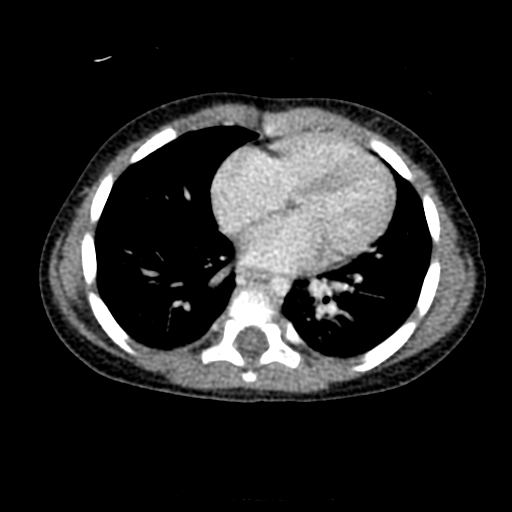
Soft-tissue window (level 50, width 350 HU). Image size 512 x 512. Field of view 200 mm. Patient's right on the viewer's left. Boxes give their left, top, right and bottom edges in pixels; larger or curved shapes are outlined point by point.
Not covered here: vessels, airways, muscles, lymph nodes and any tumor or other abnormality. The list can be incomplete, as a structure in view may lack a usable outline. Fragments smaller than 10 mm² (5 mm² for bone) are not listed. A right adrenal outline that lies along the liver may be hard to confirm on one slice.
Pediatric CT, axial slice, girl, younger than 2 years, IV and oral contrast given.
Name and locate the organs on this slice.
- Spinal canal: outline (245, 327) (255, 327) (260, 329) (264, 333) (266, 343) (264, 349) (261, 352) (250, 355) (242, 353) (237, 349) (235, 345) (235, 336) (239, 330)
- Right lung: outline (232, 126) (244, 128) (255, 136) (219, 162) (209, 184) (211, 213) (217, 230) (229, 242) (230, 251) (218, 257) (222, 264) (209, 276) (206, 286) (213, 290) (231, 276) (233, 284) (225, 305) (198, 336) (176, 337) (161, 342) (137, 337) (116, 319) (102, 297) (98, 283) (96, 236) (110, 193) (132, 165) (185, 134) with a hole (143, 268) (159, 271) (163, 276) (153, 282) (141, 272) with a hole (177, 297) (188, 299) (192, 310) (187, 313) (179, 308) (169, 317) (168, 305)
- Left lung: outline (396, 176) (407, 181) (417, 194) (429, 232) (429, 261) (417, 299) (405, 319) (391, 333) (366, 349) (345, 354) (313, 347) (285, 315) (284, 301) (291, 293) (307, 294) (318, 320) (332, 319) (342, 311) (338, 299) (345, 293) (352, 293) (363, 280) (354, 270) (354, 265) (376, 249) (392, 219) (397, 200)
- Heart: outline (308, 131) (335, 134) (366, 150) (388, 170) (395, 196) (386, 227) (369, 245) (332, 267) (293, 272) (256, 261) (226, 236) (214, 215) (211, 187) (220, 165) (238, 148) (258, 140)
- Esophagus: left=244, top=267, right=268, bottom=278
- Bones: left=81, top=234, right=95, bottom=282; outline (90, 294) (93, 294) (103, 303) (115, 322) (124, 332) (126, 335) (124, 342) (131, 351) (126, 350) (115, 342) (103, 328) (92, 309) (90, 302); left=91, top=175, right=111, bottom=220; outline (169, 128) (175, 134) (173, 138) (141, 158) (135, 161) (131, 160) (132, 156) (147, 141) (155, 135); outline (243, 291) (252, 292) (255, 296) (261, 294) (263, 301) (272, 312) (266, 322) (277, 326) (282, 342) (299, 356) (299, 361) (295, 367) (279, 361) (267, 363) (260, 361) (270, 345) (265, 332) (254, 324) (246, 325) (239, 330) (231, 344) (243, 361) (241, 365) (221, 359) (203, 361) (203, 353) (218, 346) (222, 341) (226, 322) (233, 319) (230, 314) (231, 307) (234, 300); left=286, top=324, right=298, bottom=341; outline (410, 322) (412, 322) (415, 325) (412, 332) (393, 353) (369, 369) (355, 369) (357, 366) (362, 365) (366, 361) (366, 355) (371, 350) (384, 342) (400, 328); outline (373, 141) (380, 142) (390, 148) (405, 164) (411, 176) (407, 178) (399, 173) (388, 161) (374, 149) (371, 144); left=418, top=263, right=439, bottom=314; left=424, top=196, right=439, bottom=240
- Skin surface: outline (213, 92) (328, 97) (356, 102) (398, 120) (433, 150) (473, 222) (485, 271) (485, 288) (479, 311) (461, 341) (439, 363) (404, 385) (378, 393) (310, 402) (231, 402) (180, 396) (115, 381) (88, 367) (66, 347) (48, 319) (39, 285) (44, 241) (60, 206) (95, 152) (127, 122) (167, 102)